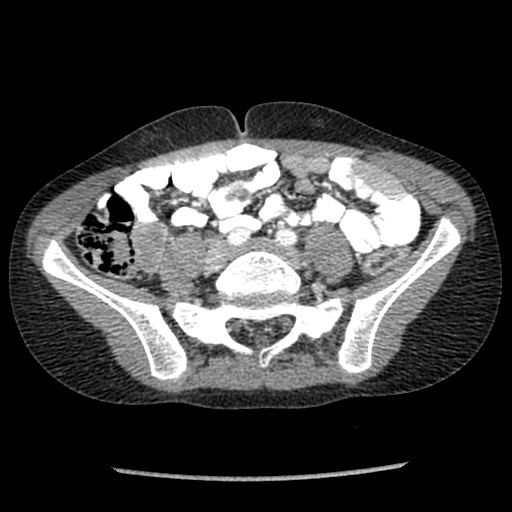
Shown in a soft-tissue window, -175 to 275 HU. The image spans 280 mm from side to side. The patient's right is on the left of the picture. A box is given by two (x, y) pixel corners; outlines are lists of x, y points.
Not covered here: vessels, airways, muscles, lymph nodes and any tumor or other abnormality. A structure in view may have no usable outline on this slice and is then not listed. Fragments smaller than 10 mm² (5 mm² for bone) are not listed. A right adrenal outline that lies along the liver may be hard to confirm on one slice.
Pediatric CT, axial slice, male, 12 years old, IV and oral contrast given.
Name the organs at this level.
Small bowel and large bowel.
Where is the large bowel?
Outline (114, 193) (121, 196) (136, 213) (132, 238) (137, 252) (137, 267) (136, 273) (130, 278) (114, 277) (92, 268) (82, 259) (80, 248) (75, 241) (78, 226) (88, 208) (93, 206) (99, 210) (103, 209); outline (394, 246) (407, 247) (409, 249) (409, 254) (399, 262) (376, 275) (369, 276) (362, 272) (361, 265) (367, 254) (375, 250).
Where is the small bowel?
At (98, 193)-(110, 207); outline (245, 143) (287, 154) (357, 158) (385, 169) (419, 205) (420, 221) (415, 237) (410, 242) (381, 245) (360, 253) (334, 221) (315, 220) (310, 226) (290, 225) (280, 216) (255, 230) (240, 226) (220, 233) (219, 221) (209, 202) (178, 189) (170, 178) (160, 189) (144, 187) (149, 194) (148, 208) (169, 230) (158, 268) (153, 273) (144, 270) (134, 236) (139, 215) (114, 187) (145, 168) (191, 162); outline (182, 206) (187, 206) (197, 212) (206, 214) (208, 217) (205, 224) (201, 227) (198, 227) (194, 224) (186, 224) (180, 226) (174, 225) (172, 222) (172, 217) (174, 213).
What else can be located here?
- Bone: outline (52, 240) (73, 265) (96, 284) (121, 297) (158, 308) (185, 354) (186, 368) (178, 377) (161, 380) (153, 376) (142, 342) (124, 316) (93, 293) (56, 277) (43, 268) (44, 253); outline (334, 298) (339, 298) (342, 310) (329, 330) (316, 338) (301, 332) (264, 366) (260, 363) (258, 354) (263, 348) (274, 345) (291, 331) (296, 321) (293, 314) (281, 313) (264, 319) (230, 317) (225, 322) (227, 333) (235, 342) (248, 348) (250, 353) (236, 351) (223, 343) (206, 343) (189, 335) (173, 316) (178, 302) (198, 304) (201, 308) (209, 310) (220, 307) (222, 303) (262, 309) (283, 302) (316, 307); outline (255, 251) (272, 253) (286, 263) (299, 277) (297, 290) (291, 294) (280, 289) (269, 293) (254, 292) (235, 295) (231, 299) (225, 293) (221, 293) (216, 287) (216, 281) (221, 273) (235, 259); outline (442, 218) (449, 220) (457, 230) (459, 243) (417, 277) (385, 311) (375, 332) (377, 345) (371, 355) (370, 365) (358, 372) (344, 369) (339, 363) (339, 351) (356, 301) (391, 285) (406, 273) (431, 242)
- Body surface (skin): outline (277, 101) (306, 102) (339, 111) (438, 152) (473, 177) (491, 213) (501, 263) (497, 313) (478, 351) (447, 378) (416, 391) (350, 398) (304, 408) (213, 409) (179, 403) (116, 404) (77, 393) (51, 376) (25, 345) (10, 302) (10, 246) (18, 218) (29, 200) (58, 175) (137, 128) (171, 112) (194, 106) (218, 106) (241, 114) (260, 104)